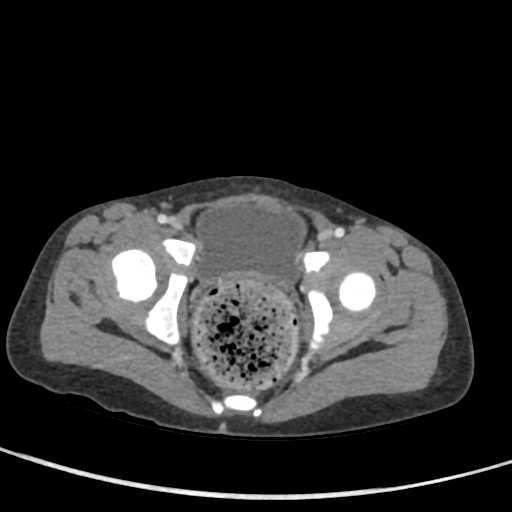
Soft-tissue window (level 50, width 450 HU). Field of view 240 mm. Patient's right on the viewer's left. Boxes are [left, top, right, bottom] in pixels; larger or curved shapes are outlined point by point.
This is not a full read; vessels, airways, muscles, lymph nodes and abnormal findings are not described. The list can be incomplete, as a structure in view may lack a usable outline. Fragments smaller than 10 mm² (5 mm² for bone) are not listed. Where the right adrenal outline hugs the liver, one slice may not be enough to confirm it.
Transverse CT slice, male, 4 years old, contrast given.
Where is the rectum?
Outline 238,276 260,278 279,288 293,304 298,322 297,348 288,368 268,387 253,391 231,390 213,381 196,357 192,338 192,320 200,297 219,282.
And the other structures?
- Urinary bladder: outline 231,204 292,212 302,219 305,230 297,251 299,273 293,281 285,283 250,274 207,281 198,277 196,267 201,253 198,221 205,211
- Right femoral head: [112, 249, 156, 301]
- Left femoral head: [338, 272, 375, 310]
- Other bones: outline 173,273 185,276 187,281 179,299 176,311 178,340 175,343 169,343 160,339 148,330 146,326 146,319 149,312 165,294 168,288 170,276; [163, 239, 194, 265]; [213, 403, 222, 413]; [225, 395, 255, 409]; [254, 410, 260, 415]; [304, 252, 329, 272]; outline 312,290 320,292 324,295 331,308 332,314 332,317 327,325 328,331 321,335 322,340 317,344 317,347 315,348 311,346 314,340 313,334 315,322 312,307 308,296 308,294
- Outer skin contour: outline 238,175 276,178 340,198 398,226 439,256 461,295 473,345 471,381 455,404 424,419 351,435 283,441 227,439 169,431 82,398 49,391 16,372 4,348 6,329 39,253 64,221 88,207 109,200 195,180